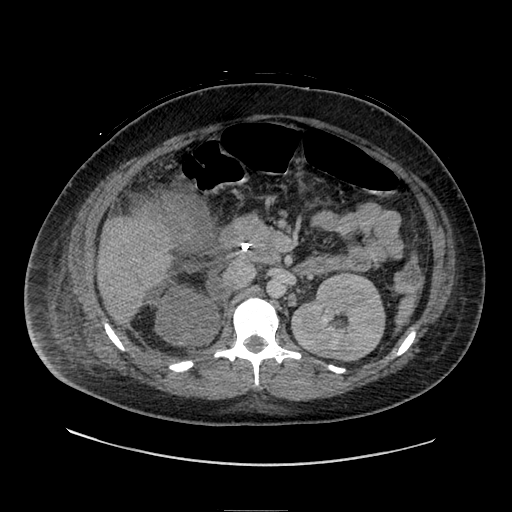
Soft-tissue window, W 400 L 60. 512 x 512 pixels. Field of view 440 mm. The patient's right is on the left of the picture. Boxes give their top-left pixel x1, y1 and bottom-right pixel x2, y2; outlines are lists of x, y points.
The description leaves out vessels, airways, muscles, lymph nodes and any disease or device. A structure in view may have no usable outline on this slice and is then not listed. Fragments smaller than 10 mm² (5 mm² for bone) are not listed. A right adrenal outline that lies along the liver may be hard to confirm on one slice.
Transverse CT slice, male aged 15, IV and oral contrast given.
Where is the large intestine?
Outline [244, 121, 275, 121, 315, 127, 335, 134, 390, 168, 398, 176, 400, 188, 390, 195, 370, 193, 311, 169, 300, 157, 293, 161, 284, 175, 254, 173, 242, 186, 221, 192, 202, 191, 179, 173, 178, 160, 189, 147, 226, 126]; x1=393 y1=251 x2=421 y2=296.
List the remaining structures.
Liver: outline [134, 207, 178, 214, 185, 224, 185, 231, 173, 251, 169, 274, 149, 291, 129, 324, 120, 325, 110, 318, 100, 295, 98, 247, 104, 222]
Right kidney: outline [179, 285, 188, 286, 209, 297, 218, 308, 220, 317, 218, 331, 209, 344, 204, 347, 181, 347, 170, 344, 155, 329, 155, 319, 162, 295, 167, 289]
Duodenum: x1=219 y1=213 x2=260 y2=260
Spinal canal: x1=246 y1=336 x2=263 y2=351
Pancreas: outline [261, 223, 272, 226, 284, 234, 279, 235, 274, 239, 274, 243, 281, 256, 280, 260, 267, 254, 256, 244, 255, 230, 257, 225]
Left kidney: outline [344, 273, 357, 274, 368, 280, 379, 293, 385, 312, 385, 326, 379, 342, 365, 355, 351, 361, 306, 350, 291, 330, 294, 312, 316, 298, 320, 283, 330, 276]
Small intestine: outline [365, 202, 377, 202, 383, 208, 399, 214, 398, 234, 404, 247, 403, 256, 365, 270, 328, 270, 306, 276, 298, 275, 294, 271, 296, 264, 317, 254, 340, 255, 348, 246, 360, 242, 357, 235, 344, 237, 333, 231, 313, 227, 310, 224, 312, 216, 320, 210, 344, 215]
Spleen: outline [413, 292, 417, 299, 413, 312, 409, 318, 398, 327, 396, 315, 400, 304, 407, 295]
Skeleton: outline [105, 324, 107, 324, 117, 336, 123, 346, 123, 349, 119, 348, 110, 339, 106, 332]; x1=170 y1=361 x2=192 y2=371; outline [250, 298, 258, 298, 273, 307, 278, 320, 274, 334, 276, 343, 281, 348, 297, 352, 300, 355, 298, 359, 285, 357, 280, 362, 274, 357, 264, 358, 258, 367, 257, 384, 254, 381, 253, 366, 249, 360, 237, 356, 233, 360, 225, 356, 215, 356, 216, 352, 229, 350, 233, 347, 236, 339, 234, 312, 239, 305] with a hole [255, 333, 267, 343, 256, 354, 249, 351, 243, 344, 246, 338]; x1=328 y1=365 x2=344 y2=373; outline [412, 332, 414, 332, 415, 334, 412, 342, 405, 351, 398, 354, 397, 352, 400, 346, 408, 335]
Outer skin contour: outline [255, 81, 337, 90, 374, 102, 407, 123, 442, 160, 469, 207, 485, 263, 483, 305, 477, 329, 466, 352, 438, 383, 422, 394, 384, 411, 328, 423, 221, 427, 179, 423, 122, 409, 62, 382, 36, 353, 24, 316, 24, 279, 28, 259, 36, 236, 59, 194, 109, 136, 145, 110, 197, 88]